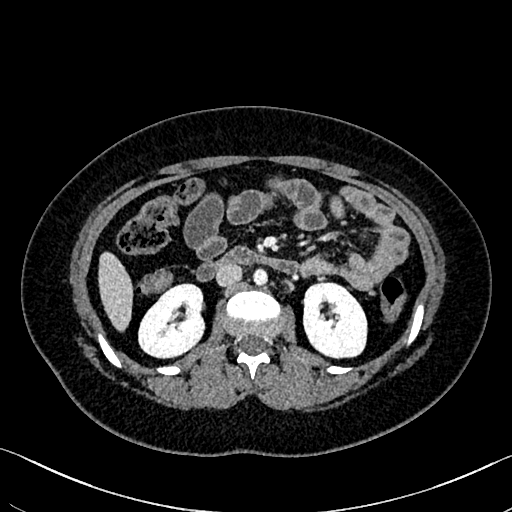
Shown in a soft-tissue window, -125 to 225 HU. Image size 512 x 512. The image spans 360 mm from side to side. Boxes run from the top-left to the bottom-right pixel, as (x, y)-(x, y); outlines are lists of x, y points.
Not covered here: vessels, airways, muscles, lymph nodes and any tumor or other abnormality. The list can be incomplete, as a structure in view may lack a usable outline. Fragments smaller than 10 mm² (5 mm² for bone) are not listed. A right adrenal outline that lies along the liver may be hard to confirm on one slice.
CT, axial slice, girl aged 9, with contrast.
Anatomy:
[{"structure": "liver", "location": ["outline (106, 251) (110, 251) (119, 260) (132, 283) (133, 299) (131, 316) (128, 326) (123, 331) (117, 330) (109, 320) (100, 294) (98, 262) (101, 254)"]},
{"structure": "large intestine", "location": ["outline (192, 177) (200, 178) (203, 181) (203, 194) (197, 201) (181, 205) (178, 208) (179, 223) (168, 228) (169, 242) (162, 249) (151, 254) (130, 255) (124, 253) (117, 246) (116, 237) (125, 223) (138, 213) (145, 202) (157, 196) (171, 195) (179, 185)", "outline (164, 268) (169, 269) (173, 273) (173, 281) (171, 285) (166, 289) (149, 297) (139, 297) (135, 292) (135, 286) (137, 282) (146, 274)", "(218, 176)-(227, 187)", "outline (390, 277) (398, 277) (401, 280) (405, 291) (401, 311) (397, 319) (391, 323) (385, 320) (382, 316) (382, 297) (380, 292) (380, 285) (384, 280)"]},
{"structure": "right kidney", "location": ["outline (181, 284) (192, 284) (201, 291) (202, 304) (199, 313) (204, 322) (203, 333) (192, 348) (180, 355) (168, 358) (152, 356) (140, 346) (138, 340) (140, 324) (146, 312) (166, 291)"]},
{"structure": "small intestine", "location": ["outline (279, 175) (302, 178) (317, 190) (328, 189) (330, 195) (339, 196) (345, 217) (338, 219) (331, 214) (329, 197) (326, 196) (321, 204) (321, 211) (327, 219) (326, 226) (311, 231) (300, 229) (293, 217) (296, 205) (286, 196) (280, 195) (275, 198) (271, 209) (247, 223) (233, 224) (223, 215) (218, 232) (227, 239) (228, 245) (222, 253) (211, 259) (200, 259) (185, 242) (184, 226) (208, 193) (213, 192) (226, 198) (247, 190) (266, 194) (270, 191) (266, 182)", "outline (344, 185) (369, 192) (376, 202) (392, 208) (395, 224) (406, 230) (411, 237) (407, 257) (368, 290) (354, 287) (340, 274) (303, 277) (299, 273) (302, 264) (317, 254) (337, 266) (344, 264) (352, 253) (366, 261) (378, 245) (381, 234) (367, 216) (356, 210) (340, 194) (340, 189)"]},
{"structure": "duodenum", "location": ["outline (236, 246) (243, 246) (258, 255) (269, 258) (293, 260) (298, 263) (297, 271) (294, 273) (287, 273) (265, 263) (227, 263) (222, 265) (207, 281) (199, 281) (197, 279) (196, 270) (200, 265) (215, 262)"]},
{"structure": "spinal canal", "location": ["outline (252, 333) (260, 335) (265, 343) (263, 351) (253, 356) (247, 354) (242, 349) (241, 345) (243, 339) (247, 335)"]},
{"structure": "left kidney", "location": ["outline (324, 282) (334, 282) (345, 288) (358, 302) (365, 315) (366, 342) (358, 355) (343, 358) (329, 357) (312, 345) (304, 330) (303, 308) (306, 290) (314, 284)"]},
{"structure": "skeleton", "location": ["outline (99, 335) (101, 335) (111, 348) (120, 363) (119, 366) (111, 362) (104, 353) (98, 337)", "(158, 366)-(179, 375)", "outline (251, 291) (262, 292) (270, 296) (279, 306) (279, 311) (277, 315) (275, 317) (266, 318) (264, 320) (246, 320) (242, 317) (234, 317) (230, 315) (227, 310) (227, 305) (230, 299) (240, 292)", "outline (242, 352) (249, 356) (256, 356) (261, 353) (265, 353) (269, 358) (269, 361) (267, 363) (260, 362) (255, 369) (254, 376) (252, 377) (250, 375) (248, 365) (245, 362) (239, 362) (237, 360) (238, 356)", "(328, 366)-(350, 373)", "outline (420, 305) (422, 307) (421, 323) (414, 338) (408, 342) (412, 324) (414, 321) (414, 316)"]},
{"structure": "outer skin contour", "location": ["outline (229, 106) (301, 110) (337, 118) (374, 132) (428, 166) (459, 198) (477, 224) (491, 270) (491, 299) (483, 333) (469, 362) (450, 389) (404, 425) (358, 445) (301, 457) (255, 453) (198, 456) (159, 451) (128, 441) (91, 419) (70, 398) (34, 345) (22, 310) (22, 268) (32, 234) (54, 197) (90, 161) (126, 136) (173, 116)"]}]